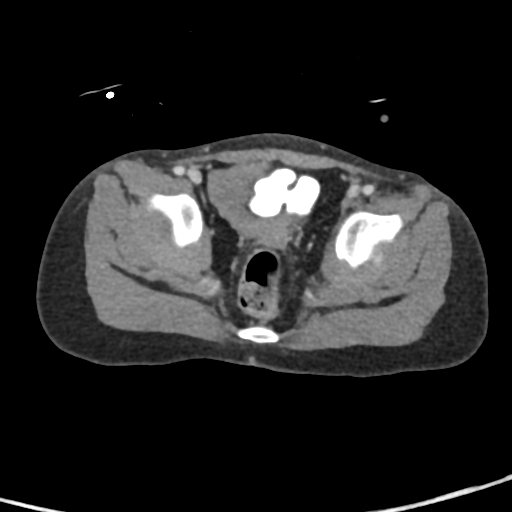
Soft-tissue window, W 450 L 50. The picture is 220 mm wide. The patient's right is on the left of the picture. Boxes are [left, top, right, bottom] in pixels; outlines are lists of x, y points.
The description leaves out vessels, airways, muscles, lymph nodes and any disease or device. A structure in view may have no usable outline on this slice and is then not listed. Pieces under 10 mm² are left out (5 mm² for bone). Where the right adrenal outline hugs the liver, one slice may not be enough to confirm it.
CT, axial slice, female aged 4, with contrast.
Structures:
- Right femoral head: [152, 222, 162, 229]
- Urinary bladder: outline 254,162 268,165 272,171 254,181 253,193 247,201 247,209 256,218 276,218 276,220 268,232 248,239 233,228 210,201 208,197 208,176 212,170
- Rectum: [238, 248, 280, 319]
- Large intestine: outline 284,167 296,173 313,177 318,181 320,190 306,219 292,230 285,248 280,249 276,247 272,232 278,221 278,216 260,217 250,211 248,204 255,193 255,183
- Uterus and cervix: [256, 233, 274, 246]
- Other bones: outline 157,194 163,196 186,194 195,202 200,213 202,224 200,235 195,241 183,246 176,243 174,239 172,221 161,210 151,205 150,200; [238, 327, 277, 342]; [335, 212, 401, 267]
- Skin surface: outline 264,132 310,138 410,172 430,182 463,211 481,245 489,292 485,334 479,346 465,360 441,369 371,377 284,373 210,359 161,365 106,365 77,357 48,336 36,303 40,260 60,207 85,176 109,160 138,150 178,149